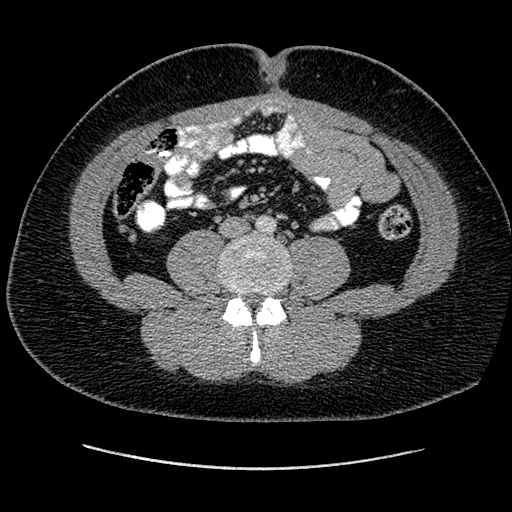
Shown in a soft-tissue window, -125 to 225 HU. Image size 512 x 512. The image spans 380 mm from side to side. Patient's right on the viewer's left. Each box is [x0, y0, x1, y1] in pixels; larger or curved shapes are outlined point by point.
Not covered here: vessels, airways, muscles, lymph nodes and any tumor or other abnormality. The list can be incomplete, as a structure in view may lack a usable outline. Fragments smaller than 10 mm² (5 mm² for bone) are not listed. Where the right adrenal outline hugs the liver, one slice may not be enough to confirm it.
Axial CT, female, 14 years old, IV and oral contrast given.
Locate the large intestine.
Outline 169,128 177,130 177,140 155,181 130,213 122,218 116,217 112,208 112,195 122,169 148,140; outline 393,206 402,206 407,210 411,218 411,226 409,230 401,237 395,239 385,239 380,232 380,219 385,211.
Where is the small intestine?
Outline 270,100 286,104 311,120 355,132 370,140 381,152 387,170 397,176 400,184 398,193 389,199 366,204 344,227 313,232 311,222 325,216 329,209 320,190 281,158 239,152 207,162 195,178 195,186 200,192 214,196 242,185 245,188 238,198 212,209 176,208 164,225 152,233 138,228 135,221 138,205 149,198 163,200 164,167 178,146 181,129 216,122.
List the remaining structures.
- Bones: outline 234,298 239,298 244,303 244,305 250,313 250,324 246,326 234,326 224,319 223,316 226,311 228,302; outline 254,333 257,337 258,347 260,351 259,359 256,362 252,361 249,358 253,347 252,342; outline 268,297 279,300 281,308 285,314 285,317 275,325 259,324 256,320 258,312 263,307 263,302
- Skin surface: outline 229,43 247,44 270,53 294,46 329,46 368,56 393,68 423,89 458,127 503,202 510,219 511,239 509,297 491,354 481,375 468,390 415,411 363,421 187,419 132,411 88,397 53,378 26,351 10,320 6,283 26,202 50,157 81,117 102,96 136,71 176,52